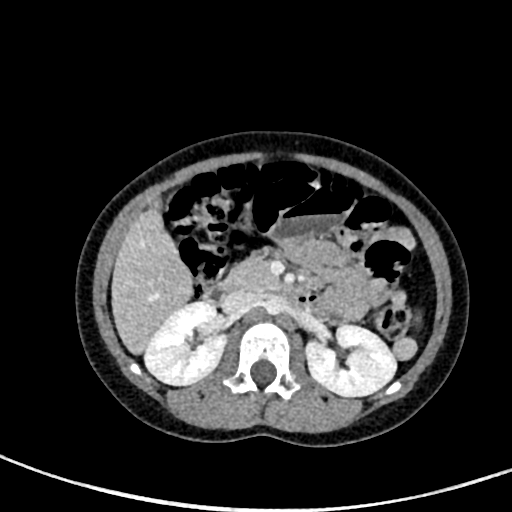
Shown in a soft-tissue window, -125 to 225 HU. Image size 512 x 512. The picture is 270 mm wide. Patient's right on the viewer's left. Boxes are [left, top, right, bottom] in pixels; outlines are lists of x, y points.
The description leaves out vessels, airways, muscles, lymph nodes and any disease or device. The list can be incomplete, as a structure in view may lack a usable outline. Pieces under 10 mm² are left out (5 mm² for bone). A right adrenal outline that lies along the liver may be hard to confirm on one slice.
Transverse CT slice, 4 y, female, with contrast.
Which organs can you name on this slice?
Liver, right kidney, small intestine, large intestine, duodenum, pancreas, spinal canal, left kidney and spleen.
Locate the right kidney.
Outline 198,301 207,302 215,309 216,323 227,336 223,353 216,367 201,380 188,385 170,385 148,370 144,355 150,341 167,319 180,308.
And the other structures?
- Liver: outline 158,194 162,199 163,229 189,272 192,292 156,328 144,350 134,354 122,341 114,319 111,297 113,273 130,227
- Small intestine: outline 183,184 189,184 195,194 196,198 189,212 190,219 205,233 207,237 207,241 205,243 200,242 193,233 185,235 175,241 168,233 164,225 162,214 164,211 165,199 175,188; outline 287,160 316,168 321,187 345,188 358,201 372,193 391,202 391,220 409,227 416,240 413,255 400,277 407,296 405,304 388,302 370,311 363,319 332,326 285,299 282,284 300,284 307,274 286,257 275,241 252,232 245,248 237,250 234,247 231,231 242,215 239,192 245,186 259,187 282,180 287,174
- Large intestine: outline 238,162 282,162 286,169 281,179 256,186 244,184 239,189 237,201 240,214 230,230 232,253 227,267 201,298 194,299 192,271 180,256 178,242 192,235 200,244 205,244 209,237 192,218 191,210 198,196 191,182 198,174; outline 323,171 338,174 354,181 362,188 363,196 360,199 357,199 344,186 323,186 320,182 321,172; [375, 304, 410, 341]
- Duodenum: outline 220,282 225,282 229,284 232,290 225,296 221,304 217,306 211,302 206,301 204,298 209,290
- Pancreas: [227, 258, 281, 294]
- Spinal canal: [250, 361, 276, 386]
- Left kidney: outline 344,324 354,324 373,332 387,346 395,359 393,377 384,386 368,395 353,397 339,395 318,383 310,373 305,347 312,339 335,353 335,361 342,370 350,369 346,360 355,348 353,345 342,348 336,338 336,330
- Spleen: [393, 337, 417, 360]; [412, 309, 424, 329]
- Bones: [131, 364, 139, 373]; outline 258,324 274,325 287,340 289,374 291,381 299,386 287,399 276,391 267,392 265,390 277,375 275,365 266,357 258,358 250,366 249,374 255,384 255,390 234,393 224,383 225,380 237,373 240,346 244,335 249,329; [387, 382, 400, 393]
- Skin surface: outline 250,130 320,134 354,144 379,156 424,193 455,236 469,287 467,327 461,350 446,380 427,403 409,419 385,433 334,447 306,447 267,437 222,443 178,439 154,429 130,413 106,388 86,356 76,320 76,271 86,237 102,209 127,183 173,152 201,140